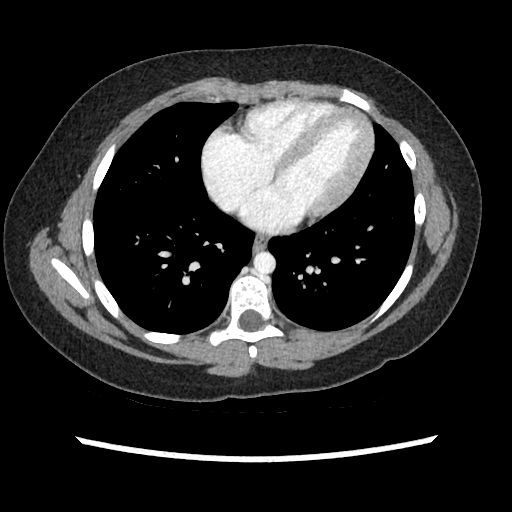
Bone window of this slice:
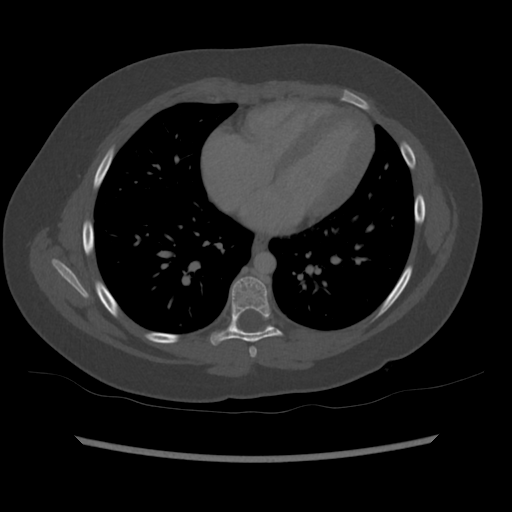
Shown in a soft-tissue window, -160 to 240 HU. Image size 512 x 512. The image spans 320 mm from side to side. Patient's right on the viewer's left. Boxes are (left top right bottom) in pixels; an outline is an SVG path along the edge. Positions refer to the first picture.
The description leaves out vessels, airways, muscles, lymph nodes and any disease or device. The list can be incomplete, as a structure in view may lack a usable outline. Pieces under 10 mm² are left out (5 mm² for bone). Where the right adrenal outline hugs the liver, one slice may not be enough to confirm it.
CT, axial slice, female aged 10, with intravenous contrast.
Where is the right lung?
Outline M183 102L236 104L235 110L205 138L199 154V172L207 199L220 212L251 231L253 240L249 260L229 284L227 299L219 314L194 331L169 333L147 329L130 318L106 286L96 260L94 205L118 151L155 114Z with a hole M216 241L223 244V253L213 245Z with a hole M160 249L176 255L160 258L155 255Z with a hole M195 259L201 267L191 273L190 284L184 286L181 270H186Z; area 95.2 cm².
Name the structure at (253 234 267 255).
Esophagus.
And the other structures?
Heart: outline M296 96L344 104L361 111L372 126L373 148L356 186L338 206L297 231L263 233L226 214L211 199L202 174V151L214 130L236 124L253 106Z; area 69.8 cm²
Vertebral canal: (239 309 263 331)
Left lung: outline M376 125L393 139L411 175L413 238L407 260L391 290L368 315L340 329L307 327L283 313L274 298L272 275L276 269V258L268 243L273 238L289 237L310 228L353 194L374 154Z with a hole M333 255L342 260L338 264L331 263L329 259Z with a hole M354 257H365L366 260L357 264Z with a hole M309 263L320 267L321 273L306 274L304 270Z with a hole M299 273L304 274V290L297 278Z; area 63.1 cm²
Bone: outline M53 259L60 261L73 272L87 292L88 296L86 298L58 272L52 264Z; (82 220 93 254); outline M112 146L113 155L109 166L98 186L94 188L93 179L95 172L100 162Z; outline M97 281H99L105 287L115 301L118 310L117 316H114L101 302L95 288V283Z; (145 332 178 344); outline M246 276H252L264 284L268 291L267 302L269 306V316L265 318L258 311L248 308L239 315L236 325L245 332L261 331L266 326L271 325L282 334L263 337L256 341L230 338L222 340L214 345L210 341V336L215 332L225 330L231 321V289L237 280Z; (249 346 257 357); outline M344 90H347L360 97L367 103L369 108L363 109L353 103L342 100L341 98Z; outline M408 266H411V274L405 287L391 305L376 317L382 305Z; (400 142 415 168); (414 194 425 223)
Body surface (skin): outline M288 44L340 46L387 63L412 80L433 101L463 141L479 181L481 221L473 263L454 308L439 328L411 352L352 381L326 389L205 402L169 401L122 391L95 378L38 333L11 292L1 264V223L18 184L69 109L86 91L110 74L136 62L174 52Z